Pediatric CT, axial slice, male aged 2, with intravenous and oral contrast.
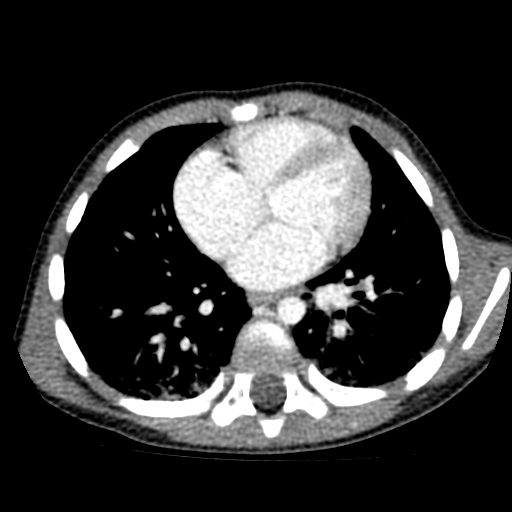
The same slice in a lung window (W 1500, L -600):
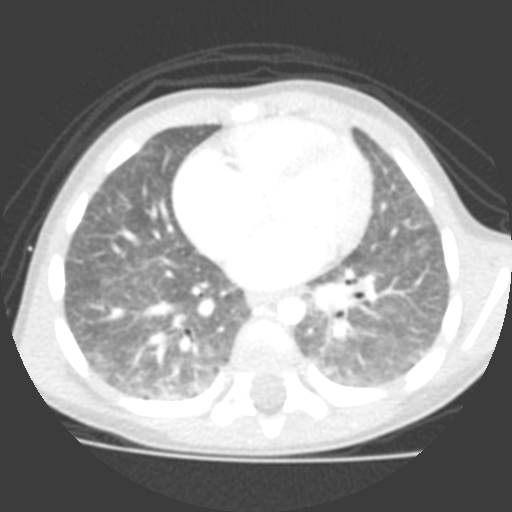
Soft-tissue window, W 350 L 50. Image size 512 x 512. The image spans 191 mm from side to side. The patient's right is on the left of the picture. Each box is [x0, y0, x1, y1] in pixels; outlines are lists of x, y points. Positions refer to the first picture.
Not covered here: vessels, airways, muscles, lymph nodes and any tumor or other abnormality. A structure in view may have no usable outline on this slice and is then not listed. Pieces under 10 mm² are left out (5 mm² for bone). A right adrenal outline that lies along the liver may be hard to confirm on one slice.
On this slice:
[{"structure": "spinal canal", "location": ["[249, 373, 285, 409]"]},
{"structure": "right lung", "location": ["outline 202,124 216,124 219,128 196,145 179,165 171,183 171,207 177,224 195,250 217,266 228,280 229,285 221,289 219,295 222,297 240,290 248,313 234,318 238,327 230,345 216,348 204,337 197,337 193,332 191,335 185,333 187,315 174,303 160,300 141,310 132,310 130,313 135,320 159,316 170,316 170,319 164,328 151,333 135,349 124,373 113,371 114,364 99,353 93,361 90,360 91,356 82,350 68,323 64,298 65,263 70,242 88,204 111,173 159,132 with a hole 202,281 209,286 194,296 191,288 with a hole 204,296 210,296 216,303 207,318 195,310 with a hole 112,306 125,308 127,314 117,320 107,320 105,318"], "area": "about 32.6 cm² on this slice"},
{"structure": "left lung", "location": ["[295, 324, 321, 353]", "outline 354,129 365,133 391,158 425,207 439,234 447,274 447,303 433,340 413,355 367,353 362,349 363,338 373,334 355,326 352,316 361,311 378,318 380,316 373,306 382,296 394,291 391,287 377,291 377,274 374,271 358,276 352,268 346,267 335,279 314,283 338,266 360,243 372,215 374,176 370,162 354,141"], "area": "about 19.8 cm² on this slice"},
{"structure": "heart", "location": ["outline 276,116 302,116 319,121 343,134 354,145 369,173 369,210 355,244 331,265 288,287 253,290 238,284 185,231 176,213 174,183 189,156 210,138 239,124"], "area": "about 36.5 cm² on this slice"},
{"structure": "esophagus", "location": ["[248, 290, 285, 311]"]},
{"structure": "skeleton", "location": ["[48, 255, 64, 299]", "outline 59,319 63,321 66,325 83,356 86,365 86,375 81,374 71,364 60,346 55,329 56,321", "[66, 193, 87, 231]", "[106, 140, 137, 170]", "outline 220,374 223,375 222,388 209,401 209,406 207,409 197,414 176,417 156,417 138,414 120,403 122,399 144,401 182,401 193,399 208,390", "outline 242,373 252,375 250,379 248,396 251,400 255,413 252,415 241,414 235,417 226,425 218,425 212,417 212,412 214,408 229,393 234,385 236,374", "[232, 104, 256, 120]", "[261, 419, 282, 437]", "outline 286,373 295,375 303,388 313,396 319,398 325,405 326,411 321,417 316,418 306,410 300,408 289,412 284,410 284,404 287,398 287,388 284,377 284,374", "outline 311,365 313,365 326,379 335,384 352,388 378,389 384,392 384,395 377,399 357,405 336,405 326,398 310,382 308,370", "outline 395,150 404,155 425,180 432,199 431,205 429,205 418,193 403,171 394,154", "outline 439,349 443,350 444,355 439,367 433,375 422,385 414,389 407,389 406,387 408,382 406,378 409,372 426,356 435,350", "[442, 229, 458, 280]", "[443, 296, 461, 340]", "outline 503,268 507,268 508,270 507,284 484,320 472,344 465,349 462,346 481,315 494,287 497,277"]},
{"structure": "outer skin contour", "location": ["outline 286,81 340,86 384,106 425,145 467,211 488,228 510,236 511,281 506,305 510,304 510,309 484,367 447,402 405,425 353,445 308,453 222,455 159,448 100,429 57,408 38,389 22,359 16,339 16,324 42,230 77,165 113,125 151,102 189,91 245,88"]}]